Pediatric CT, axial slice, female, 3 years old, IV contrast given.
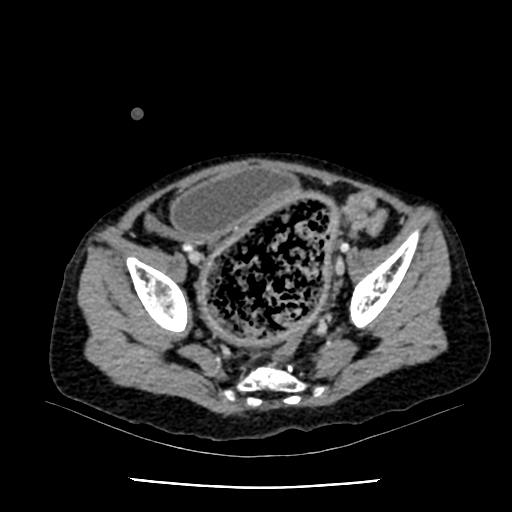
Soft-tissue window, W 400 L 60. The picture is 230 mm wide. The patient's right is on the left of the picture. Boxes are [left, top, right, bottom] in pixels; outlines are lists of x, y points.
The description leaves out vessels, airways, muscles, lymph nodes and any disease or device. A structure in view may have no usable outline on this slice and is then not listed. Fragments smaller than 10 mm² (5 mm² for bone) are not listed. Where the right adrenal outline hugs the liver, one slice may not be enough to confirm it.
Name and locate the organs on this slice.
[{"structure": "bladder", "location": ["outline 256,164 292,173 299,182 299,189 257,211 221,237 192,237 173,225 170,205 181,193 208,178"]},
{"structure": "rectum", "location": ["outline 302,189 316,190 329,196 339,208 339,224 331,245 325,304 307,326 284,341 255,347 229,343 211,330 201,314 198,285 202,269 212,253 247,220"]},
{"structure": "large bowel", "location": ["[342, 192, 388, 238]"]},
{"structure": "bone", "location": ["outline 129,257 134,257 161,272 179,288 187,308 187,321 183,330 179,332 168,330 157,323 148,313 137,294 128,269 126,261", "[225, 390, 234, 400]", "[238, 367, 304, 391]", "[249, 398, 259, 403]", "[284, 396, 300, 403]", "[314, 387, 323, 397]", "outline 415,231 418,234 416,246 402,280 382,310 370,322 358,327 353,322 350,312 351,299 355,287 391,256"]},
{"structure": "body surface (skin)", "location": ["outline 253,152 288,152 327,160 420,196 443,211 462,244 489,330 487,360 472,381 449,394 362,423 289,431 239,441 210,441 127,423 82,405 60,391 49,363 52,323 64,273 89,229 113,208 177,169 209,158"]}]